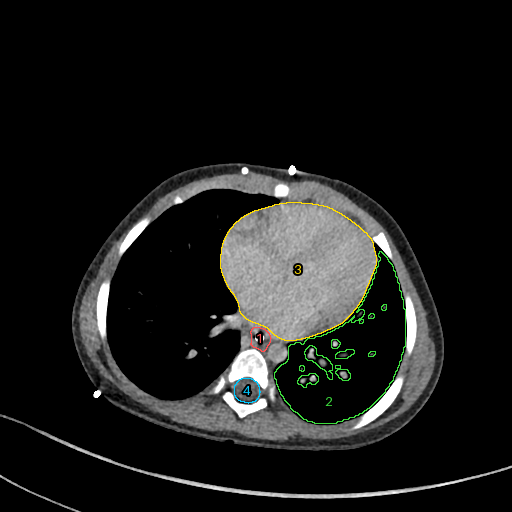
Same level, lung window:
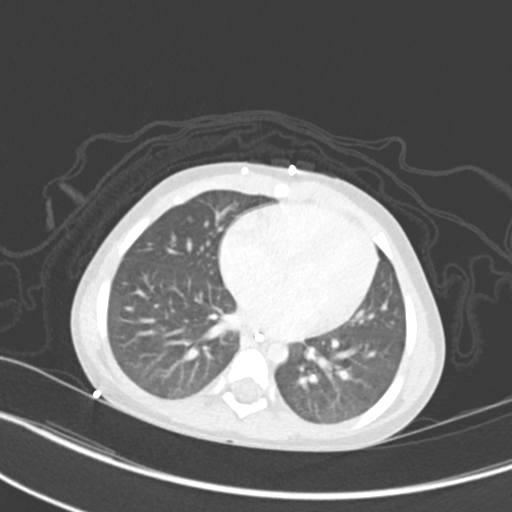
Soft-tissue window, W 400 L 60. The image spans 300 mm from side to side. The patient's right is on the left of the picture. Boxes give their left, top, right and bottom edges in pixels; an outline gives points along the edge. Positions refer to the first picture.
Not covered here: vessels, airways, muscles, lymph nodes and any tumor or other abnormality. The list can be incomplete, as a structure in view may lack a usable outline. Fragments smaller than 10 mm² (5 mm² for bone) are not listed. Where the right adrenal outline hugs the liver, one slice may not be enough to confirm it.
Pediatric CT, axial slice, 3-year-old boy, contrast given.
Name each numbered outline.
1: esophagus
2: left lung
3: heart
4: spinal canal
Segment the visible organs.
- Right lung: outline (208, 190) (261, 194) (272, 198) (273, 202) (238, 215) (225, 230) (219, 244) (219, 271) (224, 286) (235, 301) (235, 310) (223, 313) (217, 307) (220, 315) (211, 313) (208, 317) (218, 321) (204, 337) (215, 338) (229, 330) (236, 332) (239, 335) (238, 349) (224, 369) (196, 393) (165, 399) (137, 385) (114, 357) (108, 340) (110, 287) (126, 251) (155, 220) (173, 206) with a hole (190, 347) (195, 347) (198, 354) (191, 360) (184, 360) (183, 356)
- Heart: outline (286, 202) (318, 204) (341, 213) (367, 233) (376, 255) (376, 265) (365, 293) (353, 312) (330, 329) (296, 340) (281, 339) (266, 327) (246, 319) (240, 313) (220, 268) (222, 243) (233, 224) (254, 210)
- Spinal canal: left=234, top=378, right=260, bottom=403
- Esophagus: left=250, top=327, right=271, bottom=351
- Left lung: outline (379, 251) (393, 266) (405, 309) (405, 346) (393, 380) (369, 408) (354, 417) (336, 423) (307, 421) (284, 400) (274, 372) (287, 360) (290, 344) (302, 344) (307, 338) (341, 326) (354, 315) (352, 322) (363, 315) (362, 309) (356, 311) (372, 283) (380, 259) with a hole (310, 345) (316, 349) (317, 355) (325, 357) (332, 365) (329, 371) (331, 379) (324, 369) (305, 357) (304, 352) with a hole (347, 349) (354, 352) (346, 358) (335, 357) with a hole (338, 369) (346, 369) (350, 377) (343, 380) (335, 372) with a hole (310, 373) (318, 377) (314, 384) (309, 382) (304, 387) (297, 382) (302, 375)
- Bones: left=96, top=284, right=108, bottom=333; outline (144, 220) (147, 223) (143, 229) (125, 249) (121, 250) (120, 247) (128, 233) (137, 224); left=175, top=197, right=181, bottom=203; left=216, top=380, right=224, bottom=391; outline (227, 393) (231, 394) (233, 398) (240, 404) (251, 405) (260, 399) (263, 399) (265, 401) (265, 405) (256, 411) (253, 411) (244, 416) (240, 416) (226, 402) (224, 396); left=229, top=350, right=267, bottom=387; left=270, top=387, right=273, bottom=399; left=275, top=184, right=287, bottom=195; outline (398, 379) (401, 380) (401, 386) (392, 402) (374, 419) (357, 427) (356, 426) (361, 421) (363, 416) (382, 398) (393, 383); left=374, top=234, right=391, bottom=257; left=406, top=299, right=415, bottom=350
- Skin surface: outline (222, 163) (288, 168) (291, 175) (298, 169) (340, 180) (378, 203) (403, 232) (439, 316) (443, 359) (437, 382) (425, 403) (407, 423) (384, 439) (362, 447) (319, 451) (256, 447) (207, 439) (128, 413) (108, 402) (94, 388) (80, 361) (72, 333) (74, 301) (89, 265) (118, 224) (159, 184) (185, 170)